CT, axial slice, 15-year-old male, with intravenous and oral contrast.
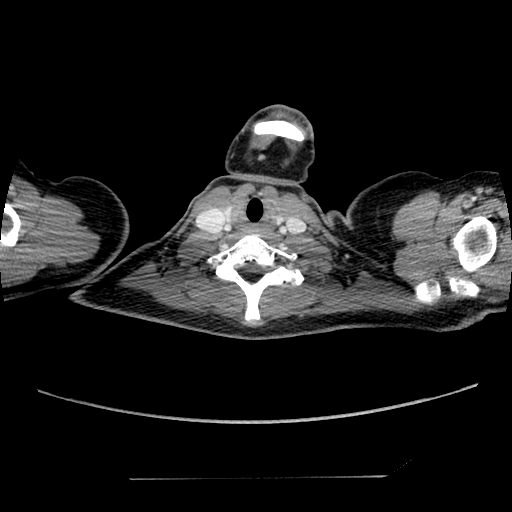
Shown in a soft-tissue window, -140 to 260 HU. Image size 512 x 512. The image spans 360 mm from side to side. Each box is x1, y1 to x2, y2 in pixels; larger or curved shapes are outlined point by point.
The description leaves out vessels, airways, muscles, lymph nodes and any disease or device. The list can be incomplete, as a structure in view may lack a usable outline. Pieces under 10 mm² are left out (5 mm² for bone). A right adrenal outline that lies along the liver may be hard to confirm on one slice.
Structures:
| Organ or tissue | Where |
|---|---|
| Spinal canal | x1=238 y1=262 x2=264 y2=282 |
| Bones | x1=1 y1=204 x2=20 y2=246; outline [253, 234, 258, 235, 269, 246, 290, 257, 275, 252, 272, 262, 266, 265, 260, 264, 253, 257, 245, 259, 242, 264, 238, 263, 234, 268, 245, 282, 253, 285, 266, 274, 272, 273, 281, 266, 293, 271, 299, 270, 303, 279, 296, 286, 286, 286, 283, 282, 266, 286, 258, 300, 259, 319, 247, 320, 245, 318, 247, 309, 246, 295, 234, 281, 223, 279, 216, 274, 216, 267, 223, 262, 218, 261, 215, 256, 231, 248, 243, 237]; x1=254 y1=120 x2=303 y2=140; x1=417 y1=277 x2=439 y2=302; x1=450 y1=278 x2=478 y2=295; x1=453 y1=216 x2=496 y2=271 |
| Skin surface | outline [273, 105, 291, 107, 308, 120, 313, 132, 314, 155, 305, 186, 322, 207, 330, 210, 345, 208, 365, 188, 401, 172, 424, 172, 440, 178, 457, 178, 477, 171, 493, 173, 499, 181, 510, 215, 511, 282, 510, 295, 503, 308, 473, 325, 452, 331, 357, 327, 277, 339, 239, 339, 94, 309, 60, 291, 43, 291, 24, 297, 8, 297, 1, 291, 1, 213, 19, 168, 24, 167, 48, 180, 84, 176, 101, 182, 123, 204, 129, 221, 129, 244, 139, 246, 164, 234, 181, 217, 192, 200, 222, 172, 228, 148, 242, 126, 257, 111] |